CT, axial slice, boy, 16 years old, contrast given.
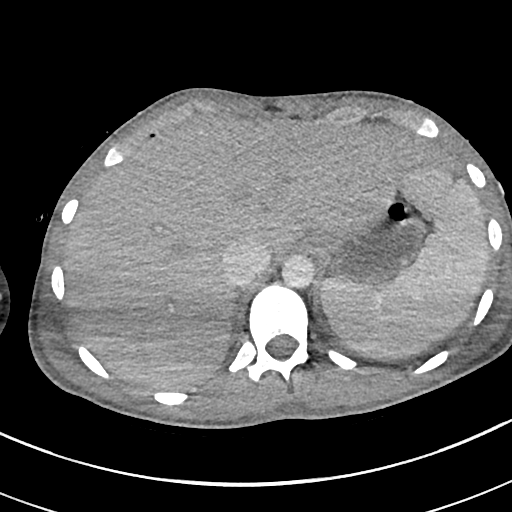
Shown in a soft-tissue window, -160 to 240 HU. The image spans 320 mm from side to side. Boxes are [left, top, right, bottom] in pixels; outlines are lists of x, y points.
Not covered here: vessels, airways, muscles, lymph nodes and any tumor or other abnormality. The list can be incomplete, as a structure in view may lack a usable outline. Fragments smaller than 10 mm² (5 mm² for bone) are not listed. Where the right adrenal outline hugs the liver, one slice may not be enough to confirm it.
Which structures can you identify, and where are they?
[{"structure": "spinal canal", "location": ["outline 278,336 286,336 291,342 292,349 290,354 286,358 277,358 273,356 270,352 270,342 272,339"]},
{"structure": "liver", "location": ["outline 200,113 260,121 385,124 435,144 458,159 464,170 458,175 436,167 410,171 401,178 394,194 371,224 342,233 316,231 289,245 242,290 229,348 215,372 191,387 147,387 127,381 108,369 82,337 66,295 66,248 77,210 91,188 156,136 177,122"], "area": "230.2 cm²"},
{"structure": "spleen", "location": ["outline 424,170 438,170 462,180 475,195 488,246 481,285 464,319 428,348 399,358 359,354 343,344 330,326 320,298 321,284 325,278 333,276 366,288 379,288 392,282 418,259 435,228 420,207 404,193 403,180"], "area": "65.0 cm²"},
{"structure": "stomach", "location": ["outline 398,194 420,212 426,227 423,241 410,263 396,276 377,286 363,285 334,273 328,261 330,238 371,226 380,218 387,202"], "area": "21.6 cm²"},
{"structure": "bones", "location": ["outline 56,267 60,268 63,275 64,292 61,298 59,298 55,294 51,284 51,277", "outline 71,200 77,201 77,207 71,220 65,223 62,219 62,212 65,205", "outline 80,347 84,347 98,361 106,372 108,376 107,377 97,374 84,363 79,355", "[105, 148, 122, 165]", "outline 159,392 183,393 186,397 178,404 163,404 159,402 154,396", "outline 273,285 293,291 305,307 307,357 290,370 287,379 279,371 267,369 256,381 250,377 246,365 234,372 229,367 247,341 257,350 250,330 252,303 263,289 with a hole 279,333 288,333 299,342 291,357 285,361 274,359 264,349 269,339", "outline 330,351 337,352 345,356 353,361 355,365 350,369 344,369 330,357", "outline 443,351 447,352 447,356 445,360 439,365 420,373 415,372 429,359", "[417, 119, 437, 137]", "outline 468,164 471,164 476,167 483,174 485,182 481,187 477,186 472,181 467,170", "outline 486,290 490,290 492,292 492,301 484,316 478,323 475,324 474,320 478,310 478,306", "outline 493,219 496,221 501,230 501,242 497,249 495,249 490,243 488,236 488,225 490,221"]},
{"structure": "skin surface", "location": ["[1, 274, 9, 327]", "outline 190,88 215,88 259,96 342,90 383,92 415,102 446,121 481,156 510,204 510,349 453,383 379,411 329,419 281,419 219,431 171,427 120,415 68,393 52,382 37,364 28,336 30,301 48,219 69,181 109,135 157,100"]}]